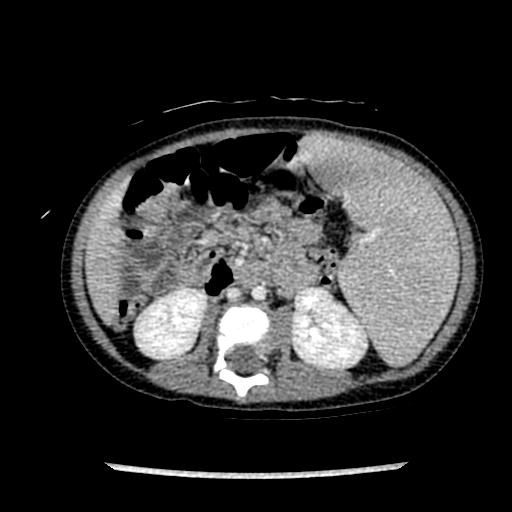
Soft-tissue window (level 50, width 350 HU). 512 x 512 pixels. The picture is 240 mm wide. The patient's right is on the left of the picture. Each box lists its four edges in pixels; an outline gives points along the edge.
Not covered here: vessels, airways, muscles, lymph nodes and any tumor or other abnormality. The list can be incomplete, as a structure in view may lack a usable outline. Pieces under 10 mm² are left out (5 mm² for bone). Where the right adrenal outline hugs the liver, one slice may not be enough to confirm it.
CT, axial slice, 2-year-old male, contrast-enhanced.
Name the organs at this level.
Liver, large intestine, small intestine, right kidney, duodenum, stomach, left kidney and spleen.
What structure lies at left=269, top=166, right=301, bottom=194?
Stomach.
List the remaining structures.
- Liver: outline (115, 188) (119, 189) (115, 206) (119, 240) (119, 295) (115, 314) (111, 323) (108, 323) (100, 315) (92, 300) (86, 276) (85, 256) (92, 218)
- Large intestine: outline (127, 292) (138, 293) (144, 299) (127, 327) (122, 331) (117, 331) (113, 327) (114, 321) (120, 303) (120, 299); outline (189, 145) (195, 146) (200, 153) (199, 162) (187, 181) (189, 198) (155, 219) (139, 216) (130, 219) (123, 217) (122, 196) (134, 170) (155, 156); outline (260, 131) (293, 132) (297, 136) (298, 158) (292, 163) (271, 165) (252, 178) (246, 186) (248, 198) (243, 209) (228, 211) (213, 206) (210, 203) (208, 185) (210, 175) (216, 170) (217, 161) (211, 147) (225, 137); left=293, top=189, right=328, bottom=219; left=316, top=245, right=339, bottom=291
- Small intestine: outline (203, 145) (209, 148) (215, 160) (215, 167) (206, 179) (206, 199) (211, 208) (233, 214) (243, 213) (250, 203) (250, 182) (260, 181) (268, 194) (289, 207) (298, 218) (323, 225) (315, 282) (298, 287) (289, 301) (275, 292) (283, 279) (282, 270) (277, 265) (237, 259) (225, 253) (212, 255) (207, 260) (197, 285) (182, 284) (151, 297) (121, 287) (122, 220) (160, 220) (188, 202) (192, 198) (189, 181) (202, 160)
- Right kidney: outline (181, 288) (200, 289) (206, 297) (206, 309) (196, 339) (188, 351) (177, 357) (163, 360) (148, 357) (134, 342) (133, 329) (136, 319) (152, 301)
- Duodenum: outline (218, 255) (226, 257) (233, 263) (257, 263) (272, 266) (279, 271) (281, 281) (274, 287) (233, 285) (220, 299) (212, 300) (204, 290) (202, 282) (209, 263)
- Left kidney: outline (308, 287) (321, 288) (342, 302) (365, 331) (367, 349) (354, 366) (340, 369) (318, 367) (305, 362) (296, 354) (292, 344) (294, 299) (299, 290)
- Spleen: outline (309, 135) (346, 140) (395, 158) (428, 182) (449, 214) (458, 250) (458, 275) (453, 298) (430, 340) (405, 365) (393, 366) (383, 359) (340, 287) (338, 268) (364, 234) (340, 202) (307, 169) (299, 144) (303, 137)
- Bones: outline (246, 306) (258, 308) (265, 314) (267, 319) (266, 330) (256, 340) (251, 342) (235, 342) (222, 353) (222, 358) (225, 362) (225, 368) (236, 376) (248, 378) (260, 373) (267, 377) (268, 381) (266, 384) (252, 385) (242, 396) (238, 394) (236, 388) (231, 383) (220, 378) (221, 371) (219, 369) (216, 370) (214, 367) (221, 350) (218, 339) (224, 334) (220, 330) (221, 319) (230, 308)
- Skin surface: outline (283, 116) (322, 117) (397, 135) (426, 154) (457, 187) (475, 219) (483, 253) (479, 303) (460, 346) (436, 375) (406, 395) (379, 403) (325, 411) (288, 413) (209, 409) (155, 398) (121, 383) (106, 372) (81, 344) (62, 298) (62, 249) (68, 227) (81, 201) (117, 162) (166, 136) (211, 120)